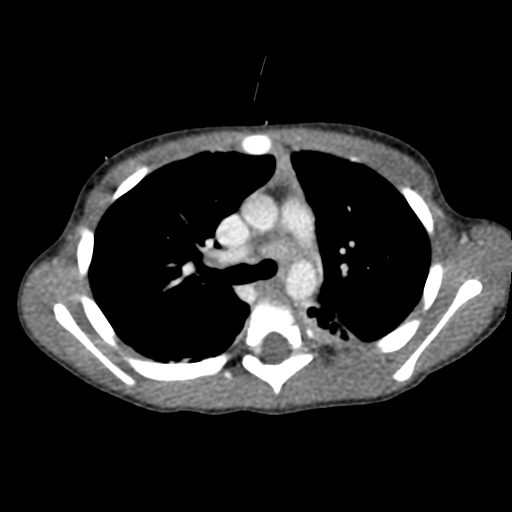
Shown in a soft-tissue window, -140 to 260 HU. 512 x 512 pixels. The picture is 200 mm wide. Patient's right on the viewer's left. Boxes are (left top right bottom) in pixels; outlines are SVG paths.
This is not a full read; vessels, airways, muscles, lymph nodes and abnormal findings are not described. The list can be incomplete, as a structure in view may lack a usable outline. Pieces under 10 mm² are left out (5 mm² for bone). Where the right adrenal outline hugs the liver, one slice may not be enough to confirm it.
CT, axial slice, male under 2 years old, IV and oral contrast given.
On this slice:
Right lung: outline M204 152L264 156L267 159V179L247 194L234 211L220 219L210 237L200 242L193 241L201 263L207 268L225 270L240 264L257 266L265 261L267 275L228 285L235 296L247 305L248 311L241 328L222 351L200 358L183 355L178 359H155L127 343L98 304L90 283L94 239L104 215L119 198L153 172Z with a hole M189 258L195 262L200 275L188 277L163 294L160 290L179 274V266Z; 37.3 cm²
Spinal canal: (260 333 289 364)
Thymus: outline M282 155H286L289 157V164L303 193L304 198L290 184H280L271 187H268L266 185L276 172V158Z; 1.0 cm²
Esophagus: (266 278 285 297)
Left lung: outline M301 151L328 154L374 171L404 198L427 235L429 266L419 299L393 329L377 339H361L344 326L333 328L330 321L324 323L309 312L320 305L324 266L316 234V217L292 165V155Z; 26.0 cm²
Bones: outline M58 303L62 304L65 307L76 325L93 345L116 367L130 377L133 383L128 384L118 377L56 319L54 306Z; (77 230 93 274); outline M83 296L91 300L97 306L110 325L113 331L112 337L114 345H111L106 342L90 322L86 315L81 300Z; outline M141 168L147 169L144 175L132 187L115 198L114 195L120 185Z; outline M219 356H224L226 359L215 373L201 375L185 380H159L147 377L137 371L128 360L130 358L153 363L176 364L201 362L203 360L216 358Z; (242 135 270 153); outline M298 354H309L312 358L284 381L279 391L277 392L274 391L272 386L267 381L252 373L243 364V359L247 355L253 356L263 365H276L280 364L293 355Z; outline M264 302L276 307H283L289 311L293 319L292 324L297 326L299 330L301 341L299 347L294 348L288 339L277 331L268 332L256 346H251L246 342L252 313L257 305Z; outline M413 320H417L419 323L412 336L400 348L388 352L382 351L378 343L393 331Z; outline M469 279H476L481 284V289L479 293L460 305L448 318L439 331L417 357L411 374L406 379H396L393 376L394 374L409 359L411 355L432 332L452 304L460 287Z; (403 188 432 231); (424 264 442 309)
Skin surface: outline M309 121L363 126L402 140L425 158L445 196L457 209L510 228L511 272L506 303L510 307L495 329L476 347L407 391L374 403L286 414H203L151 410L119 399L63 368L30 339L18 311L22 279L33 261L63 228L86 181L107 159L132 144L177 130Z